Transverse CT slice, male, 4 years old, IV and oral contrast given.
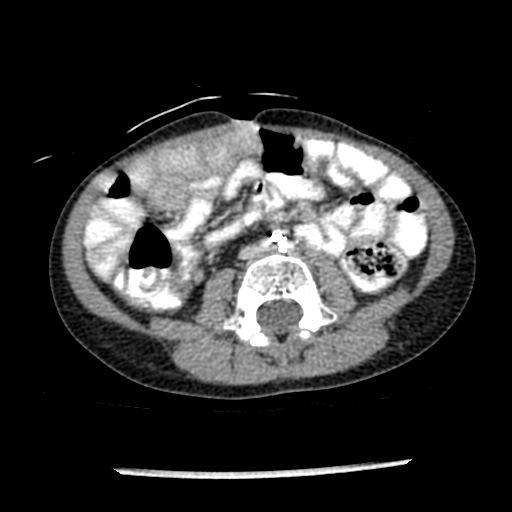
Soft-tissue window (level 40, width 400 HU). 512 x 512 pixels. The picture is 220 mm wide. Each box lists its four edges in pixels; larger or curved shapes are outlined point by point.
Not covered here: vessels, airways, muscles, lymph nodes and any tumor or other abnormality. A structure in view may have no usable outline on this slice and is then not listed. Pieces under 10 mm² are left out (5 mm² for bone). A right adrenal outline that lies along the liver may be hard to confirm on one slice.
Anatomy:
[{"structure": "small bowel", "location": ["outline (256, 124) (259, 174) (306, 179) (309, 176) (308, 137) (344, 142) (388, 166) (423, 200) (426, 241) (421, 252) (411, 258) (384, 237) (357, 234) (335, 258) (297, 238) (292, 230) (296, 224) (316, 222) (326, 212) (348, 201) (346, 194) (327, 180) (323, 181) (319, 203) (286, 200) (284, 207) (272, 211) (257, 224) (214, 249) (207, 249) (203, 243) (205, 236) (241, 218) (249, 210) (254, 185) (246, 182) (234, 198) (217, 200) (212, 204) (210, 218) (195, 226) (189, 240) (171, 236) (156, 214) (144, 213) (134, 222) (111, 279) (105, 282) (94, 274) (82, 246) (84, 231) (99, 196) (117, 173) (153, 150)"]},
{"structure": "large bowel", "location": ["outline (150, 217) (157, 219) (170, 240) (196, 245) (202, 252) (193, 273) (191, 288) (182, 304) (172, 312) (135, 306) (111, 285) (122, 266) (136, 226)", "left=258, top=126, right=306, bottom=177", "outline (363, 238) (379, 238) (390, 243) (407, 263) (407, 268) (402, 275) (376, 293) (360, 290) (338, 264) (339, 257) (347, 247) (353, 241)"]},
{"structure": "bone", "location": ["outline (273, 256) (292, 258) (305, 265) (320, 302) (335, 315) (335, 319) (315, 331) (309, 329) (308, 337) (303, 338) (300, 335) (303, 329) (299, 326) (303, 316) (301, 305) (293, 298) (266, 300) (257, 307) (255, 315) (259, 330) (268, 342) (266, 345) (254, 346) (248, 340) (242, 339) (235, 329) (224, 328) (224, 325) (232, 318) (243, 318) (245, 315) (237, 306) (237, 302) (239, 289) (248, 268) (253, 263)"]},
{"structure": "body surface (skin)", "location": ["outline (284, 106) (327, 114) (391, 144) (415, 160) (446, 191) (467, 224) (475, 256) (473, 284) (459, 316) (435, 343) (410, 361) (374, 377) (332, 389) (251, 400) (211, 400) (152, 389) (114, 371) (74, 338) (62, 321) (52, 296) (49, 251) (56, 222) (68, 198) (98, 166) (146, 132) (174, 118) (199, 110) (248, 117)"]}]